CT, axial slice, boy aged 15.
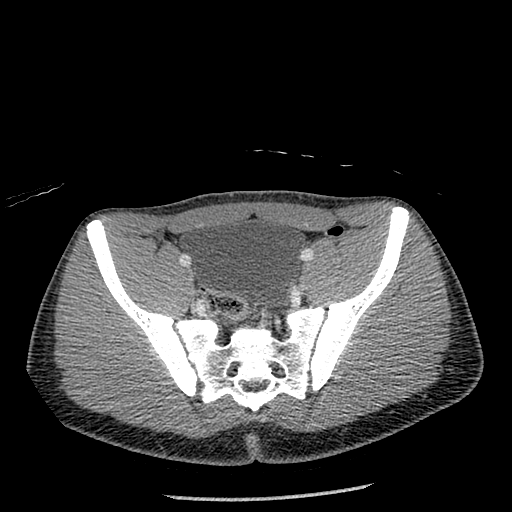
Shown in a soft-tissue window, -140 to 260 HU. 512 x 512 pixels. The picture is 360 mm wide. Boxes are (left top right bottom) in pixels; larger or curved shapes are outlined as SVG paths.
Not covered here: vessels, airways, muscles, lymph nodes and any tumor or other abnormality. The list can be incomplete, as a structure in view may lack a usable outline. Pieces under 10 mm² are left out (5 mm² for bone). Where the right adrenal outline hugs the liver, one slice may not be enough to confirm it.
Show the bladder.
Outline M247 221L290 226L305 236L295 281L281 305L261 304L208 288L198 280L193 260L180 244V236L185 232Z.
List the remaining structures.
Large bowel: outline M199 287H203L216 294L231 296L242 300L249 307L248 315L240 321L231 322L210 314L204 304L198 289Z; outline M334 224L341 225L344 228V233L339 237L326 236L323 232L324 230Z
Bone: outline M397 207L407 211L408 221L393 275L360 316L330 376L318 389L309 382L300 399L282 392L256 409L239 403L229 394L204 401L202 392L205 385L200 380L196 382L192 395L179 388L145 333L108 289L87 229L94 220L103 226L117 276L138 307L169 316L175 323L181 320L213 322L217 328L215 343L227 348L238 330L262 329L279 342L287 340L292 331L288 323L292 312L316 307L326 310L332 303L361 293L380 265L390 216Z with a hole M233 360L241 365L236 374L229 375L226 370Z with a hole M270 361H277L283 366L286 374L283 378L271 374Z with a hole M242 379H267L269 384L261 392H245L239 386Z
Body surface (skin): outline M236 190L387 196L411 206L429 227L451 264L477 330L483 366L471 391L454 404L385 439L308 463H251L237 467L178 463L102 443L63 423L32 379L27 359L40 303L80 223L94 212L107 208L140 209L202 194Z